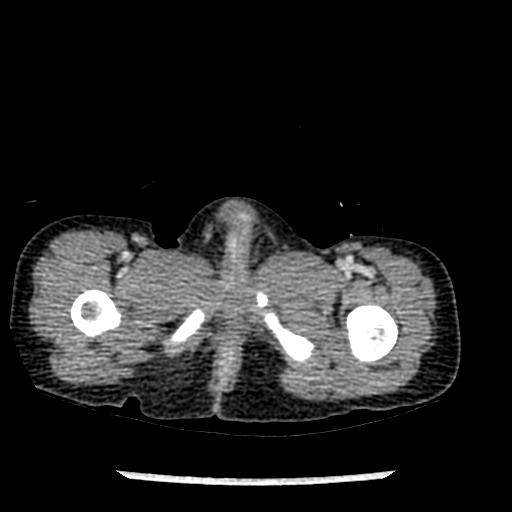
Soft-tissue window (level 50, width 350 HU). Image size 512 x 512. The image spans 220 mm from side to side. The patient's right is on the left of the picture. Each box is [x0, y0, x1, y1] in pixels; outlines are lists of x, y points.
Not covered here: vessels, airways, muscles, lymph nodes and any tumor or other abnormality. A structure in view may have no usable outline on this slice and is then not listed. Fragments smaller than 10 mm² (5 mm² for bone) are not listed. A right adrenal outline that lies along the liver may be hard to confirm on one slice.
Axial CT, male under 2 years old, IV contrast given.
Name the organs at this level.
Right proximal femur and left proximal femur.
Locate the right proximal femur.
Outline 89,290 100,290 106,293 120,315 119,322 116,327 107,329 93,336 88,336 77,328 74,325 70,314 70,309 74,300 81,293; 3.2 cm².
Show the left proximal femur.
Outline 363,306 376,306 383,309 390,316 397,330 397,335 391,348 385,354 373,359 364,359 354,353 348,330 348,315 352,310; 3.9 cm².
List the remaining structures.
- Other bones: [176, 311, 202, 338]; [257, 293, 267, 306]; outline 269,313 272,313 276,317 278,323 284,329 305,338 312,344 313,347 310,350 310,354 308,357 300,361 294,359 288,354 274,331 265,320 266,314
- Skin surface: outline 228,197 248,198 264,204 317,243 375,235 408,240 432,252 451,280 460,328 459,364 444,394 431,403 413,408 358,412 306,423 243,424 218,420 164,420 130,406 85,407 45,393 30,375 11,325 14,274 29,240 49,223 80,214 134,218 160,237 171,239 205,206